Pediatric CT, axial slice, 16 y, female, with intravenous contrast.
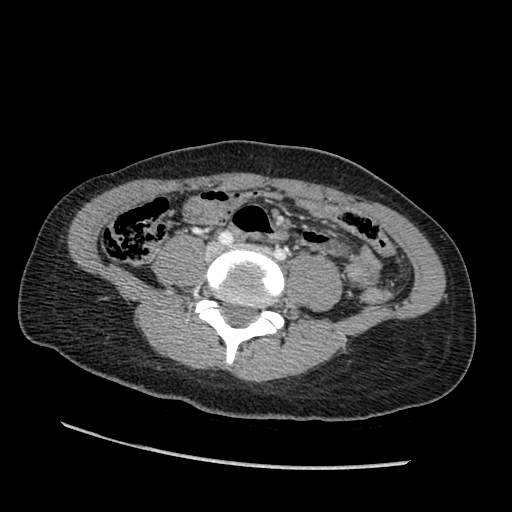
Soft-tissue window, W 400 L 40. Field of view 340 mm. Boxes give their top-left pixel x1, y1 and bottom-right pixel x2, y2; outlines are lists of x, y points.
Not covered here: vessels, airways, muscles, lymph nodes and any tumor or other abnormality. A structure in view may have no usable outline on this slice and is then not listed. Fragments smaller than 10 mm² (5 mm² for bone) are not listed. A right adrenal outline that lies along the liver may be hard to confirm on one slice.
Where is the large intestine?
Outline [163, 195, 171, 200, 171, 224, 167, 236, 152, 261, 146, 265, 128, 265, 109, 259, 99, 245, 100, 234, 105, 224, 112, 218]; outline [296, 197, 351, 208, 364, 213, 381, 228, 397, 253, 390, 257, 379, 255, 366, 241, 340, 225, 327, 219, 310, 215, 303, 207, 294, 201]; outline [370, 287, 383, 287, 387, 289, 391, 293, 391, 298, 383, 303, 361, 303, 358, 300, 360, 293, 363, 290].
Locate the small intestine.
Outline [207, 189, 222, 189, 231, 192, 262, 190, 280, 194, 279, 198, 260, 196, 248, 198, 247, 201, 261, 205, 274, 225, 289, 233, 288, 239, 283, 243, 257, 241, 236, 237, 227, 225, 186, 221, 182, 215, 185, 200]; outline [303, 230, 315, 230, 331, 238, 345, 242, 354, 254, 360, 250, 362, 244, 366, 244, 382, 266, 377, 284, 368, 285, 360, 289, 351, 287, 345, 275, 347, 258, 344, 256, 335, 257, 323, 250, 304, 247, 299, 239, 300, 233].
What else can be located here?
Bones: outline [204, 299, 216, 303, 216, 308, 220, 315, 232, 328, 246, 328, 256, 321, 263, 311, 272, 311, 279, 314, 283, 319, 283, 324, 273, 333, 255, 335, 240, 342, 237, 346, 233, 361, 228, 363, 226, 361, 225, 341, 215, 328, 203, 320, 195, 310, 196, 305]; outline [236, 249, 260, 253, 272, 261, 280, 271, 284, 282, 283, 288, 277, 295, 270, 294, 262, 281, 262, 278, 265, 276, 265, 270, 259, 265, 247, 260, 245, 262, 234, 263, 233, 267, 231, 266, 229, 268, 225, 278, 217, 288, 210, 285, 207, 278, 207, 271, 210, 265, 222, 254]
Skin surface: outline [225, 140, 302, 146, 346, 158, 391, 185, 447, 233, 465, 264, 475, 310, 473, 354, 464, 375, 448, 393, 425, 405, 361, 421, 234, 419, 205, 413, 181, 401, 152, 397, 95, 375, 24, 334, 18, 319, 18, 294, 24, 267, 44, 220, 67, 193, 86, 180, 140, 160]